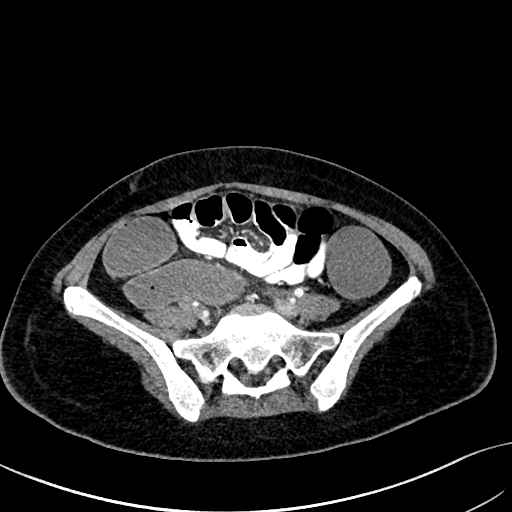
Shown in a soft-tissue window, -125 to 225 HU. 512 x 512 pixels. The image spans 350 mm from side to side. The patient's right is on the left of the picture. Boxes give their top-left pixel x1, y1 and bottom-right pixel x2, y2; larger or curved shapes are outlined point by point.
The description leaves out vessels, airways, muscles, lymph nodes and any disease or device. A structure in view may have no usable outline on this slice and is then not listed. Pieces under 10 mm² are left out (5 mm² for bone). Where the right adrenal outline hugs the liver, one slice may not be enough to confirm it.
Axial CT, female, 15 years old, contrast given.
Outlined structures:
Small bowel: outline [228, 190, 284, 203, 298, 210, 313, 205, 328, 208, 335, 217, 335, 227, 325, 242, 322, 271, 297, 284, 283, 281, 273, 284, 224, 259, 199, 253, 184, 245, 170, 221, 169, 210, 182, 202]
Large bowel: outline [142, 216, 165, 220, 173, 232, 177, 249, 164, 265, 186, 258, 203, 260, 240, 275, 247, 283, 245, 291, 226, 305, 209, 306, 192, 300, 162, 308, 135, 307, 121, 289, 126, 279, 112, 277, 107, 272, 102, 253, 119, 224]; outline [350, 225, 360, 226, 372, 232, 386, 249, 391, 261, 391, 274, 384, 286, 373, 295, 362, 299, 349, 299, 338, 293, 328, 278, 326, 268, 326, 245, 329, 238, 340, 228]
Bone: outline [71, 286, 83, 288, 116, 315, 161, 340, 167, 346, 180, 369, 194, 383, 203, 399, 195, 420, 185, 418, 176, 409, 169, 397, 165, 378, 156, 361, 137, 340, 98, 319, 75, 314, 66, 307, 64, 292]; outline [265, 312, 276, 313, 305, 332, 335, 333, 338, 341, 323, 349, 302, 375, 288, 368, 287, 385, 258, 397, 224, 392, 223, 374, 203, 380, 191, 360, 174, 353, 175, 341, 205, 337, 225, 316, 255, 316] with a hole [275, 353, 284, 358, 286, 367, 264, 386, 247, 388, 226, 370, 228, 361, 237, 356, 249, 369, 256, 371]; outline [411, 277, 415, 277, 419, 282, 419, 291, 380, 322, 364, 338, 349, 364, 345, 385, 339, 397, 328, 408, 320, 409, 318, 398, 311, 388, 333, 357, 344, 334, 383, 303]
Body surface (skin): outline [221, 146, 280, 148, 332, 162, 387, 188, 425, 215, 446, 237, 471, 273, 491, 314, 497, 353, 486, 385, 452, 407, 379, 437, 319, 453, 259, 461, 180, 461, 117, 451, 68, 433, 20, 404, 1, 383, 1, 324, 28, 265, 41, 246, 82, 207, 124, 176, 172, 154]